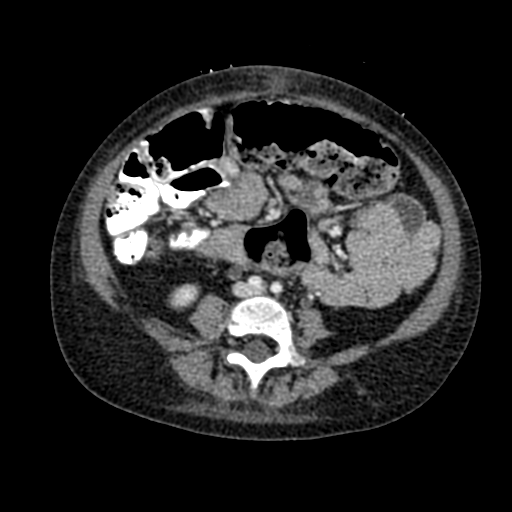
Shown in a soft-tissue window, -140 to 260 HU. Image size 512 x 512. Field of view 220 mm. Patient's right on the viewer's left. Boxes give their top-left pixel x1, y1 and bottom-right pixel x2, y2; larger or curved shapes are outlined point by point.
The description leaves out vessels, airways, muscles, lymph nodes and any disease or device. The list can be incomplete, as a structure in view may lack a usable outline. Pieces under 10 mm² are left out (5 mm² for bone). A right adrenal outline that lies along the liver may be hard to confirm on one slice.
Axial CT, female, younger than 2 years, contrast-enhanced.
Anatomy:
The small intestine is at outline [184, 221, 193, 222, 199, 227, 208, 227, 212, 230, 236, 223, 247, 224, 239, 233, 239, 251, 243, 259, 256, 269, 247, 269, 238, 279, 230, 279, 226, 275, 226, 271, 231, 265, 229, 261, 207, 255, 193, 248, 189, 250, 171, 249, 169, 246, 169, 236, 179, 229]; outline [225, 157, 234, 160, 241, 172, 259, 174, 265, 182, 269, 195, 263, 207, 253, 219, 223, 220, 218, 218, 213, 210, 202, 202, 213, 193, 228, 187, 233, 182, 221, 164, 221, 160]; outline [282, 174, 317, 182, 328, 193, 329, 209, 317, 218, 316, 228, 329, 249, 326, 268, 331, 273, 345, 275, 352, 272, 346, 247, 352, 213, 396, 193, 403, 193, 419, 203, 426, 219, 441, 231, 433, 272, 418, 286, 378, 308, 352, 303, 332, 305, 321, 301, 301, 280, 315, 261, 311, 210, 307, 205, 288, 198, 277, 180]. Large intestine: outline [270, 95, 303, 98, 379, 132, 399, 154, 401, 178, 398, 187, 371, 197, 349, 199, 335, 194, 320, 178, 306, 175, 300, 168, 264, 173, 242, 169, 234, 157, 224, 155, 219, 163, 229, 183, 183, 208, 173, 207, 159, 197, 159, 211, 149, 215, 140, 225, 148, 230, 142, 257, 131, 264, 120, 263, 112, 252, 103, 205, 109, 184, 130, 147, 150, 130, 188, 108, 199, 105, 228, 107, 249, 97]; outline [294, 205, 302, 206, 309, 212, 312, 261, 302, 272, 280, 277, 260, 269, 244, 256, 241, 246, 242, 234, 255, 224, 278, 220]. The right kidney is at outline [185, 282, 197, 283, 200, 287, 200, 294, 193, 304, 187, 309, 172, 309, 166, 303, 168, 295, 170, 292]. Bones: outline [257, 293, 273, 298, 287, 313, 291, 333, 289, 350, 294, 353, 291, 356, 294, 363, 288, 362, 283, 366, 270, 367, 253, 387, 247, 371, 240, 364, 229, 362, 227, 356, 231, 353, 239, 353, 252, 363, 261, 363, 276, 355, 280, 350, 279, 343, 268, 335, 261, 333, 234, 335, 230, 332, 229, 325, 236, 323, 232, 319, 234, 309]. The skin surface is at outline [243, 65, 278, 65, 309, 70, 351, 84, 378, 98, 427, 138, 449, 167, 465, 197, 477, 233, 481, 262, 480, 301, 475, 325, 460, 359, 441, 386, 423, 404, 395, 421, 364, 431, 289, 441, 252, 441, 203, 435, 139, 417, 103, 401, 76, 378, 60, 350, 50, 305, 50, 256, 62, 207, 82, 168, 109, 133, 153, 96, 194, 76].